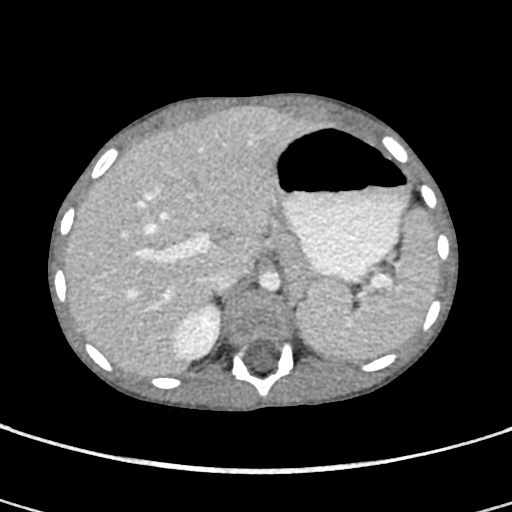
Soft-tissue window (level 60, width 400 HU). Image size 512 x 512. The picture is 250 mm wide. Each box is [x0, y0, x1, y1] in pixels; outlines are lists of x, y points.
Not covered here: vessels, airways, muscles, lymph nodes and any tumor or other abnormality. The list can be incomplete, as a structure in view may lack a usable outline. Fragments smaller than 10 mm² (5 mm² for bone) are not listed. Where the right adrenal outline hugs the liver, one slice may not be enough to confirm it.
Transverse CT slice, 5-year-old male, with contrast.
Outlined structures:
Liver at outline 235,106 271,107 298,118 327,123 294,134 273,156 270,177 277,222 282,229 275,235 271,247 238,284 187,311 173,324 171,348 178,359 189,362 186,369 163,376 126,372 90,345 72,322 65,283 65,257 76,212 92,184 131,145 161,130. Right kidney at [171, 303, 220, 360]. The vertebral canal is at [244, 338, 278, 371]. The stomach is at outline 325,125 348,128 375,143 405,168 413,186 411,199 401,217 398,241 378,266 354,286 328,277 313,276 294,237 278,216 272,180 276,154 294,136. Pancreas at outline 282,233 288,233 293,238 300,257 309,274 310,281 302,292 296,291 289,286 288,277 280,259 276,245 276,237. Left adrenal: [288, 290, 301, 306]. Spleen at outline 413,206 426,209 436,221 436,250 441,261 440,287 421,326 407,341 366,359 331,361 321,357 306,345 300,335 296,322 297,303 317,278 344,284 357,299 372,290 390,290 403,247 402,219. Bone: [55, 270, 65, 300]; [60, 209, 74, 234]; [86, 344, 111, 370]; [92, 149, 117, 177]; [152, 377, 179, 388]; outline 285,345 288,345 291,350 292,367 286,374 280,376 269,387 265,395 260,394 257,388 252,383 246,380 238,379 232,372 234,366 234,358 238,356 251,376 261,380 266,379 278,370 278,362 280,360 282,350; [363, 354, 395, 371]; [383, 137, 407, 162]; [421, 185, 436, 207]; [423, 301, 439, 329]; [437, 235, 448, 259]. Body surface (skin) at outline 280,92 317,94 372,114 411,147 437,183 451,216 459,258 455,294 439,334 429,348 392,381 358,397 333,403 228,411 169,405 126,396 82,362 64,336 54,311 48,285 48,250 61,204 94,155 117,132 141,116 186,98 251,97.